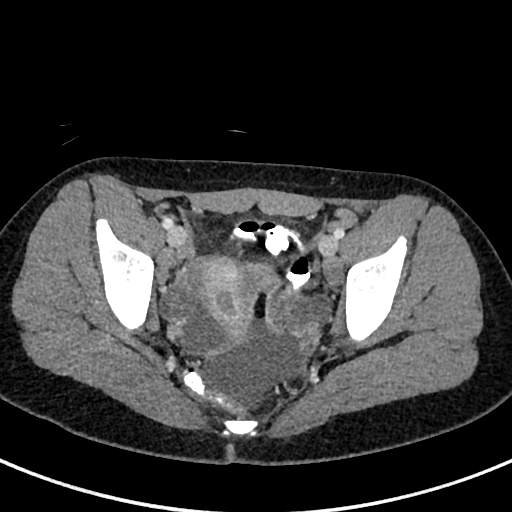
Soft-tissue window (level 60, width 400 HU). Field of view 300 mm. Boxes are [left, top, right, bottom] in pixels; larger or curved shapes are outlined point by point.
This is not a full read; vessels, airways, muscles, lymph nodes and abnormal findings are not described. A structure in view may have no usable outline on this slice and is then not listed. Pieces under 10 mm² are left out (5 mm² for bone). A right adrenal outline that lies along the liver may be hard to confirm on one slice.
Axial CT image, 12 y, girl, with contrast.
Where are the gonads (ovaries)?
Outline 204,254 207,256 198,274 199,289 210,315 228,337 229,347 222,353 200,356 186,351 170,337 160,314 159,302 183,264 194,256; [266, 289, 312, 339].
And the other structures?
Large intestine: outline 250,217 274,220 300,234 306,246 311,266 311,282 307,289 299,291 292,288 276,262 261,247 234,241 229,237 230,230 235,223
Rectum: outline 191,359 197,359 200,361 201,374 211,385 244,405 254,402 256,405 243,415 236,416 220,411 189,393 181,383 181,372 185,362
Uterus and cervix: outline 228,255 233,257 242,267 250,293 250,314 245,331 239,341 236,341 225,330 213,314 200,281 202,270 209,260 217,256
Bones: outline 99,219 107,221 118,240 147,255 153,262 150,299 145,318 140,325 131,329 119,320 105,295 96,236 96,222; [225, 420, 256, 433]; outline 400,236 406,240 406,252 390,310 370,334 362,340 356,340 350,335 346,324 348,272 355,264 385,253
Skin surface: outline 106,156 270,162 388,172 419,178 437,187 477,224 510,271 510,399 467,425 424,441 350,459 280,467 201,465 132,453 84,439 3,403 0,399 1,225 62,171 80,162